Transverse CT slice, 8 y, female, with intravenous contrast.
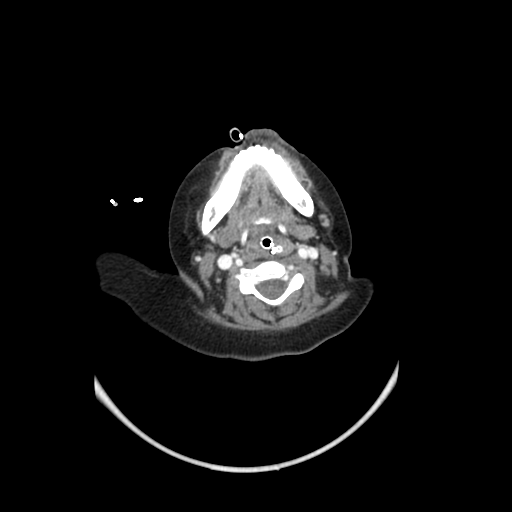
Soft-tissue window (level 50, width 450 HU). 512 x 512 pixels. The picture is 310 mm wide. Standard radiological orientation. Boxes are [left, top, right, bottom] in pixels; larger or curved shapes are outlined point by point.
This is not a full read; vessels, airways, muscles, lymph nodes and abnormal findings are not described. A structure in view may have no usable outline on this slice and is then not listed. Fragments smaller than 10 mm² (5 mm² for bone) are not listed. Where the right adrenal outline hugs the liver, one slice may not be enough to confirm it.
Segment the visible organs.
| Structure | Location |
|---|---|
| Spinal canal | [256, 279, 286, 300] |
| Bones | outline 256,145 271,148 288,163 312,200 311,215 306,216 300,213 281,194 264,169 259,166 252,167 245,173 233,205 205,234 202,231 201,222 206,203 240,150; outline 267,261 275,261 280,263 287,272 287,279 280,277 270,278 262,280 254,285 254,287 268,299 278,298 285,291 290,280 295,274 300,273 303,276 304,280 301,286 294,290 279,304 269,304 256,297 252,293 244,294 239,289 239,280 236,275 240,273 240,270 242,268 252,269 |
| Skin surface | outline 256,129 276,133 312,161 331,182 349,223 351,267 368,283 370,297 363,311 348,327 318,346 294,355 245,361 200,353 154,328 102,286 97,266 104,256 120,254 155,270 167,269 170,265 170,211 180,184 206,156 243,133 |